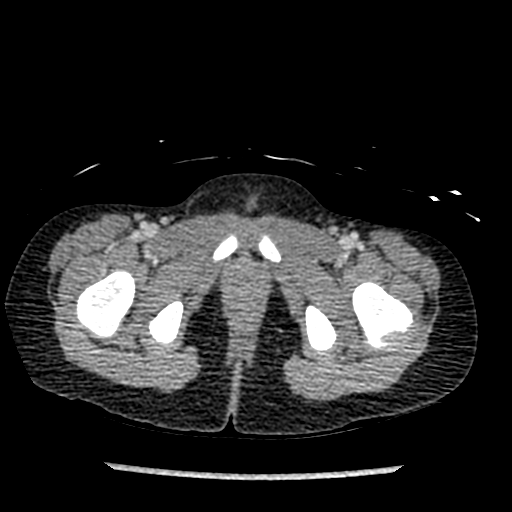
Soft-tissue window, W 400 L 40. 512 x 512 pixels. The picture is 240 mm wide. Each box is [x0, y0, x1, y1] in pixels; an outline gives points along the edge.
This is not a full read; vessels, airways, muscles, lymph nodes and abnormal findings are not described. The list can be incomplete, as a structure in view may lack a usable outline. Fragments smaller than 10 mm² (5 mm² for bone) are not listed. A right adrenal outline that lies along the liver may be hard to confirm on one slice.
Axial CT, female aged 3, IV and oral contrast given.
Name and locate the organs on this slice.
- Rectum: [226, 282, 261, 324]
- Right proximal femur: outline 118,271 126,272 132,276 135,292 116,330 108,336 98,335 80,319 76,303 82,291
- Left proximal femur: outline 368,282 373,282 389,295 404,303 410,313 409,326 405,333 398,340 387,346 377,346 370,341 353,307 352,297 354,291 361,284
- Other bones: [149, 301, 183, 343]; [213, 236, 236, 259]; [259, 237, 280, 261]; [305, 306, 336, 350]
- Skin surface: outline 237,172 284,176 303,186 336,212 415,230 442,243 465,274 476,312 475,354 460,384 439,401 416,411 361,421 314,437 252,435 232,430 169,431 56,395 41,387 26,367 5,307 11,276 34,234 51,218 71,208 96,203 171,204 208,180